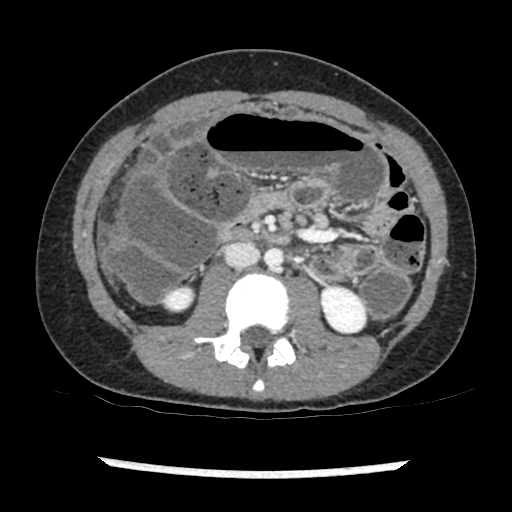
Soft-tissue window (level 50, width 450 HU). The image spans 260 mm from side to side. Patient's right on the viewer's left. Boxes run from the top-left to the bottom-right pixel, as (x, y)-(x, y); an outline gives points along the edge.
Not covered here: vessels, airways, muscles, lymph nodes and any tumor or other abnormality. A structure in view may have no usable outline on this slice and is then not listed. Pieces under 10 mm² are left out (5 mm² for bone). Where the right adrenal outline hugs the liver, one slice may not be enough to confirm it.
Axial CT, 10-year-old girl, IV contrast given.
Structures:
Vertebral canal: (248, 328)-(270, 348). The small bowel is at outline (238, 113) (285, 121) (320, 122) (362, 142) (376, 140) (385, 146) (404, 169) (406, 190) (424, 223) (425, 251) (420, 269) (409, 273) (380, 264) (342, 283) (322, 281) (312, 273) (309, 266) (312, 256) (333, 254) (350, 243) (378, 244) (377, 237) (369, 235) (361, 223) (350, 217) (363, 216) (368, 212) (372, 206) (370, 199) (345, 203) (331, 197) (324, 205) (299, 214) (284, 207) (269, 209) (239, 228) (230, 242) (221, 245) (190, 269) (173, 263) (138, 240) (120, 216) (122, 195) (129, 181) (146, 168) (165, 167) (180, 147) (200, 141) (220, 120) with a hole (248, 168) (290, 170) (301, 177) (284, 187) (253, 186) (241, 172); area 76.7 cm². Large bowel at outline (112, 227) (122, 228) (138, 244) (181, 270) (183, 279) (157, 302) (153, 304) (138, 302) (102, 258) (101, 243) (106, 231); outline (253, 101) (283, 104) (318, 114) (369, 136) (370, 139) (360, 139) (340, 127) (324, 121) (287, 118) (249, 111) (232, 111) (213, 122) (197, 140) (179, 145) (166, 165) (148, 169) (136, 168) (139, 152) (146, 145) (148, 139) (157, 132) (196, 116); (359, 268)-(411, 319); area 23.2 cm². Right kidney at (166, 288)-(192, 310); area 1.2 cm². Left kidney: (320, 285)-(367, 334); area 4.6 cm². The bone is at outline (247, 275) (270, 276) (278, 280) (285, 288) (288, 308) (285, 314) (287, 320) (278, 330) (255, 323) (240, 331) (238, 347) (249, 356) (244, 367) (240, 368) (226, 360) (216, 359) (211, 341) (197, 342) (194, 339) (215, 338) (227, 332) (228, 293) (238, 280); (253, 380)-(263, 390); (267, 338)-(295, 366). Body surface (skin) at outline (233, 49) (296, 52) (339, 66) (369, 82) (421, 121) (445, 152) (461, 182) (475, 242) (476, 272) (469, 316) (457, 345) (443, 364) (419, 383) (393, 397) (339, 409) (286, 413) (224, 411) (135, 399) (107, 391) (84, 378) (60, 354) (44, 327) (35, 286) (38, 236) (50, 192) (76, 145) (106, 111) (158, 74) (199, 56).